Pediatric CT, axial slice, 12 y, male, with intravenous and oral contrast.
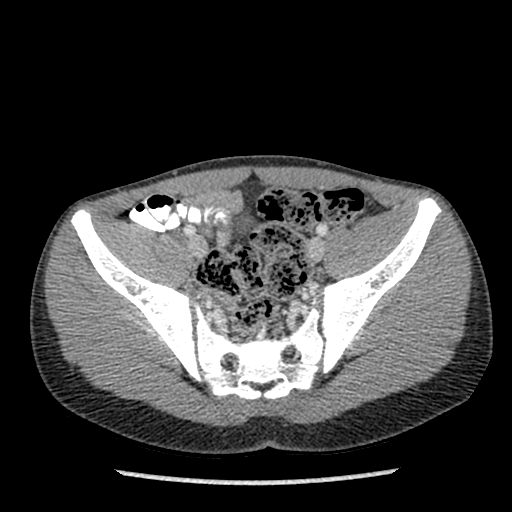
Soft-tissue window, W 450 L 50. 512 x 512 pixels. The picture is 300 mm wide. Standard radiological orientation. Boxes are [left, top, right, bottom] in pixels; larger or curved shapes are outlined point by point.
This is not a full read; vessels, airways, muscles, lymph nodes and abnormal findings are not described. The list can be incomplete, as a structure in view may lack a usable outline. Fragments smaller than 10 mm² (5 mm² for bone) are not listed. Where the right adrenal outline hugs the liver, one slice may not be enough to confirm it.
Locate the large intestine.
Outline 139,201 142,201 148,212 155,219 162,223 165,229 164,231 159,232 144,227 129,216 132,208; outline 267,186 310,191 355,186 365,192 367,204 364,211 350,221 338,225 319,222 314,226 304,247 309,278 286,310 284,332 273,337 242,339 233,335 225,311 194,282 191,272 194,265 215,246 226,244 257,227 256,199.
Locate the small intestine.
Outline 232,189 241,191 243,205 241,210 231,217 229,239 222,243 216,240 218,229 216,225 211,229 210,238 205,237 197,226 187,221 172,229 167,229 148,209 144,201 147,196 155,192 177,197 189,197 209,191.
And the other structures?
Urinary bladder: [235, 214, 254, 232]
Skeleton: outline 425,198 433,200 440,210 413,265 380,297 356,336 330,369 324,370 320,359 307,388 295,387 279,397 266,397 265,394 282,382 280,377 264,382 250,381 247,385 260,395 246,398 234,393 214,393 199,366 199,378 191,375 151,329 140,309 98,273 72,223 76,212 85,211 98,237 128,269 186,296 194,342 198,338 199,309 215,334 233,344 247,344 288,339 313,309 319,314 316,329 323,337 324,289 371,269 390,254 407,233 419,202 with a hole 289,343 297,347 302,357 298,363 291,361 293,367 286,369 280,352 with a hole 229,351 239,359 236,373 224,370 219,363 223,354; [481, 256, 490, 257]
Outer skin contour: outline 243,155 290,155 322,160 369,174 421,184 450,203 467,229 478,255 491,256 480,260 490,298 492,347 483,372 462,403 409,433 362,449 321,455 275,449 212,455 175,451 134,441 77,416 53,397 34,360 29,310 38,260 63,212 78,200 103,190 188,164